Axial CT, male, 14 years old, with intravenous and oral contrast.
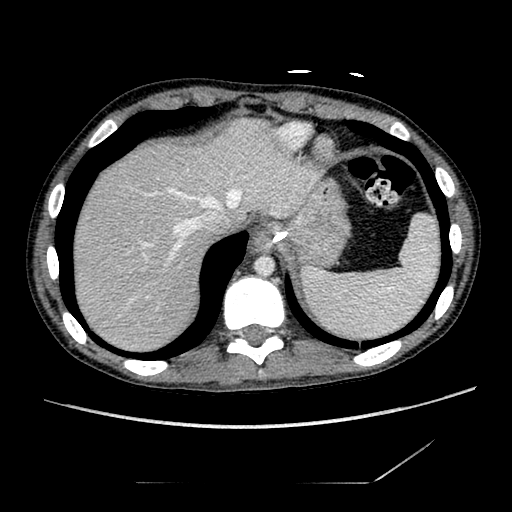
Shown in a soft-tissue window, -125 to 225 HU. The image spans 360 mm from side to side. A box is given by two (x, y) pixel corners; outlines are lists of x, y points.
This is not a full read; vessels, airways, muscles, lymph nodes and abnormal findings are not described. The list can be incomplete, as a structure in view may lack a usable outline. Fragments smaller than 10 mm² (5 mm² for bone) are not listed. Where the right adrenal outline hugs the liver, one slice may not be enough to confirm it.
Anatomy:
| Label | Position |
|---|---|
| Right lung | outline (189, 107) (210, 111) (190, 123) (162, 127) (146, 135) (100, 169) (85, 193) (71, 236) (73, 297) (82, 318) (81, 322) (72, 314) (62, 296) (60, 260) (56, 250) (56, 223) (72, 173) (95, 146) (133, 116) (143, 112); (94, 336)-(104, 344); outline (241, 232) (247, 235) (245, 252) (225, 284) (219, 312) (205, 336) (196, 345) (176, 355) (162, 359) (141, 358) (140, 355) (157, 352) (177, 340) (196, 321) (202, 304) (200, 276) (206, 255) (215, 244); about 42.1 cm² on this slice |
| Liver | outline (245, 118) (265, 124) (271, 131) (275, 147) (283, 155) (319, 168) (323, 173) (292, 217) (279, 218) (252, 211) (242, 225) (203, 250) (193, 312) (187, 324) (170, 340) (145, 351) (129, 350) (108, 342) (85, 319) (75, 284) (75, 233) (95, 184) (108, 169) (149, 144) (203, 144); about 155.5 cm² on this slice |
| Spinal canal | outline (251, 325) (257, 325) (264, 330) (265, 337) (260, 343) (253, 344) (247, 340) (245, 336) (245, 330) (248, 326) |
| Esophagus | outline (268, 220) (273, 220) (281, 225) (281, 228) (272, 235) (273, 248) (266, 253) (254, 253) (249, 248) (249, 239) (256, 228); about 3.7 cm² on this slice |
| Stomach | outline (326, 176) (339, 182) (341, 196) (347, 202) (346, 214) (351, 229) (345, 246) (330, 268) (302, 263) (288, 243) (274, 243) (274, 236) (300, 211); about 20.7 cm² on this slice |
| Heart | outline (293, 120) (302, 120) (307, 122) (311, 124) (314, 129) (314, 132) (311, 137) (296, 152) (290, 151) (282, 146) (276, 136) (276, 130) (280, 125) (285, 122); outline (322, 133) (327, 134) (334, 144) (334, 154) (329, 159) (319, 159) (313, 153) (314, 139) (319, 134); about 6.9 cm² on this slice |
| Left lung | outline (288, 283) (297, 305) (310, 322) (312, 322) (326, 334) (334, 338) (338, 338) (340, 340) (346, 340) (348, 342) (353, 343) (354, 345) (349, 347) (336, 345) (324, 341) (311, 333) (298, 320) (298, 318) (292, 311) (287, 295); outline (350, 121) (370, 124) (416, 148) (431, 170) (437, 187) (443, 195) (447, 209) (447, 218) (449, 220) (447, 241) (451, 253) (449, 276) (429, 314) (414, 329) (395, 337) (392, 336) (404, 329) (422, 311) (440, 279) (442, 271) (440, 220) (426, 182) (416, 164) (403, 153) (384, 146) (373, 135) (353, 131) (348, 126); about 16.7 cm² on this slice |
| Spleen | outline (416, 212) (433, 217) (439, 243) (435, 280) (416, 312) (401, 327) (366, 339) (338, 335) (324, 327) (312, 313) (302, 292) (301, 268) (314, 266) (335, 274) (401, 268) (399, 254); about 45.4 cm² on this slice |
| Large intestine | outline (360, 154) (397, 156) (409, 163) (416, 171) (417, 177) (415, 181) (392, 208) (388, 210) (377, 208) (365, 196) (360, 182) (344, 171) (345, 162); about 13.7 cm² on this slice |
| Skeleton | outline (49, 247) (52, 247) (54, 249) (57, 256) (58, 272) (55, 278) (51, 277) (47, 265) (46, 256); outline (59, 184) (63, 187) (63, 199) (57, 214) (53, 217) (49, 212) (48, 202) (52, 191); outline (65, 313) (70, 314) (84, 331) (86, 337) (83, 343) (78, 342) (67, 330) (63, 322) (63, 315); outline (108, 120) (111, 120) (116, 125) (116, 128) (99, 142) (94, 145) (90, 145) (90, 141) (94, 134); outline (127, 360) (162, 361) (166, 364) (166, 366) (163, 370) (155, 374) (140, 375) (128, 369) (125, 366) (124, 363); outline (252, 277) (269, 282) (276, 288) (282, 302) (283, 319) (279, 325) (274, 327) (250, 323) (237, 329) (231, 329) (226, 324) (224, 314) (226, 294) (233, 284); outline (274, 336) (281, 340) (283, 345) (279, 349) (275, 349) (268, 353) (264, 357) (263, 361) (259, 364) (249, 356) (237, 352) (229, 352) (227, 350) (228, 346) (237, 339) (245, 340) (248, 345) (254, 348) (258, 348) (268, 338); outline (394, 341) (398, 341) (400, 343) (399, 349) (393, 355) (379, 363) (369, 366) (363, 366) (354, 360) (356, 356) (369, 349); outline (396, 122) (398, 122) (405, 128) (408, 133) (407, 138) (403, 139) (390, 132) (391, 127); outline (449, 286) (453, 290) (453, 295) (450, 304) (446, 310) (438, 318) (436, 318) (435, 309) (438, 299) (442, 292); outline (437, 168) (440, 168) (445, 171) (453, 183) (453, 193) (449, 196) (443, 192) (438, 183) (436, 178); outline (453, 224) (458, 226) (461, 234) (461, 244) (457, 252) (455, 252) (452, 249) (450, 244) (450, 229) |
| Outer skin contour | outline (176, 78) (211, 78) (254, 84) (300, 83) (347, 90) (395, 108) (422, 129) (463, 175) (475, 200) (481, 228) (473, 283) (450, 328) (428, 348) (380, 375) (322, 387) (288, 387) (263, 393) (222, 395) (148, 389) (106, 377) (71, 356) (46, 326) (28, 285) (26, 242) (36, 200) (56, 161) (98, 111) (133, 88) |